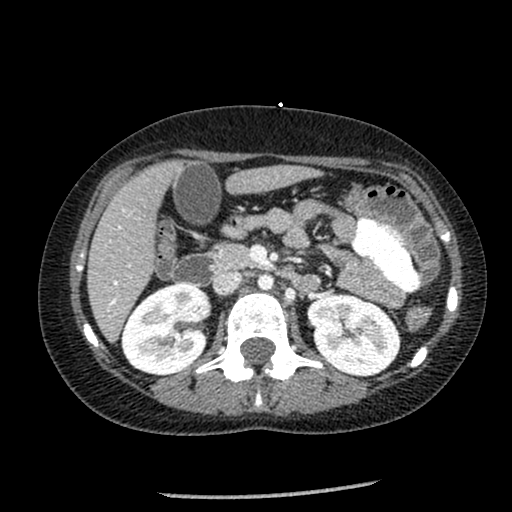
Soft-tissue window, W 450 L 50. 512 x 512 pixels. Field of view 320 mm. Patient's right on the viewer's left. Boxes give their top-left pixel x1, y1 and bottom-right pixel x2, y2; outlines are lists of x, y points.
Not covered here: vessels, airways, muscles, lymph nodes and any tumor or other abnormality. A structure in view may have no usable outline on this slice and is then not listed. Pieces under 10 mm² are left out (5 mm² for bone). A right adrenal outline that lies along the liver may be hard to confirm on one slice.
Pediatric CT, axial slice, 12 y, female, IV and oral contrast given.
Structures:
| Structure | Location |
|---|---|
| Liver | outline [178, 159, 183, 164, 163, 192, 157, 210, 153, 271, 129, 311, 116, 341, 111, 344, 100, 330, 88, 298, 86, 273, 92, 238, 108, 204, 129, 180, 151, 165]; x1=227 y1=165 x2=321 y2=194 |
| Right kidney | outline [177, 283, 200, 288, 209, 300, 210, 313, 207, 317, 197, 321, 178, 320, 172, 326, 176, 332, 186, 328, 199, 330, 205, 338, 204, 348, 192, 363, 179, 371, 168, 374, 141, 371, 127, 360, 121, 348, 126, 321, 147, 296] |
| Large intestine | x1=155 y1=217 x2=177 y2=281; outline [356, 182, 366, 187, 373, 184, 394, 184, 409, 194, 422, 216, 431, 224, 441, 254, 441, 267, 433, 280, 425, 285, 421, 283, 416, 262, 395, 229, 381, 221, 356, 213, 346, 205, 344, 200, 346, 191]; x1=405 y1=304 x2=433 y2=332 |
| Duodenum | x1=171 y1=253 x2=216 y2=285; x1=272 y1=270 x2=299 y2=280 |
| Gallbladder | x1=173 y1=161 x2=221 y2=225 |
| Pancreas | x1=215 y1=244 x2=256 y2=271 |
| Small intestine | outline [311, 196, 354, 217, 370, 218, 393, 229, 411, 256, 419, 277, 419, 291, 405, 297, 396, 310, 391, 310, 336, 287, 337, 269, 316, 245, 334, 238, 333, 217, 325, 213, 320, 213, 304, 226, 308, 243, 302, 251, 286, 245, 269, 227, 252, 231, 246, 239, 229, 239, 220, 233, 224, 219, 230, 214, 262, 213, 276, 206, 289, 211]; x1=292 y1=274 x2=320 y2=296 |
| Spinal canal | x1=239 y1=336 x2=276 y2=364 |
| Left kidney | outline [336, 294, 352, 295, 371, 302, 395, 325, 400, 338, 399, 350, 394, 360, 380, 372, 366, 377, 347, 374, 333, 366, 318, 350, 307, 310, 313, 301] |
| Bones | x1=84 y1=324 x2=97 y2=346; outline [255, 293, 267, 294, 278, 302, 286, 324, 289, 346, 294, 347, 293, 351, 297, 355, 319, 362, 322, 365, 320, 368, 300, 365, 287, 379, 272, 377, 265, 370, 273, 368, 271, 357, 275, 351, 275, 344, 266, 337, 254, 336, 244, 340, 239, 347, 244, 358, 243, 365, 253, 372, 248, 379, 232, 381, 224, 375, 220, 367, 196, 372, 200, 366, 221, 355, 220, 350, 227, 346, 227, 322, 232, 308, 240, 298]; x1=256 y1=393 x2=261 y2=405; x1=411 y1=348 x2=426 y2=366; x1=441 y1=232 x2=449 y2=241; x1=447 y1=287 x2=457 y2=311 |
| Skin surface | outline [242, 104, 328, 112, 382, 128, 423, 155, 446, 179, 471, 217, 483, 249, 487, 275, 481, 325, 467, 355, 450, 379, 425, 404, 408, 415, 385, 425, 344, 433, 313, 435, 253, 429, 217, 435, 165, 435, 131, 429, 102, 417, 73, 392, 56, 369, 40, 328, 38, 279, 50, 228, 69, 192, 102, 155, 134, 132, 182, 112] |